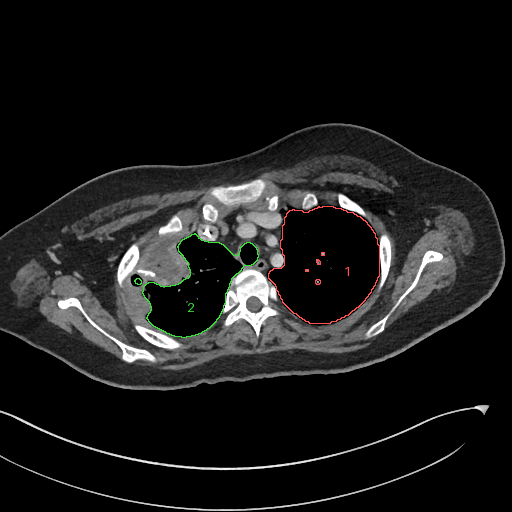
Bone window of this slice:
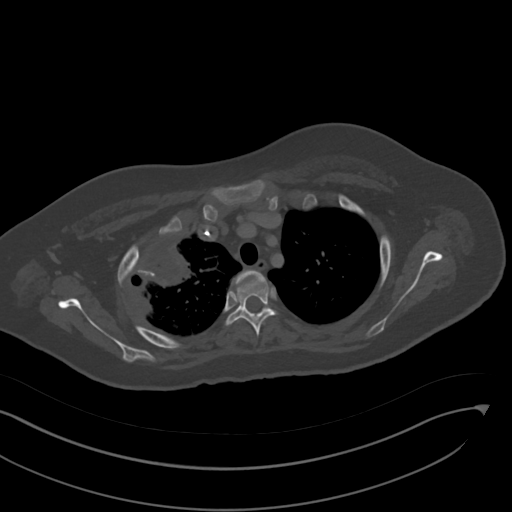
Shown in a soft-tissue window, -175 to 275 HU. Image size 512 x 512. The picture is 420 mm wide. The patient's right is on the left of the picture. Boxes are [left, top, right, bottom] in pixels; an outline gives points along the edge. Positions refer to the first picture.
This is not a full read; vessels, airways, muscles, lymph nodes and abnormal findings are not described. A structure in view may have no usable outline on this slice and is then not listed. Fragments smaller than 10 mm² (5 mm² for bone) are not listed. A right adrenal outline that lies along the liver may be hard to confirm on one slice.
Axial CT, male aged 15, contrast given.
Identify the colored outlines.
1: left lung
2: right lung
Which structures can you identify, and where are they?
- Spinal canal: [246, 296, 261, 311]
- Right lung: [134, 278, 141, 284]; outline 194,233 202,240 223,244 234,255 239,253 244,243 250,242 256,247 258,257 253,264 244,265 231,279 223,309 209,328 191,336 174,336 148,321 146,317 151,307 142,291 148,282 169,286 189,276 188,263 177,246 182,239; about 43.0 cm² on this slice
- Left lung: outline 318,206 333,206 360,216 375,233 379,245 379,276 371,292 348,315 330,323 309,323 293,313 282,302 275,285 268,278 270,270 284,264 280,240 286,213 292,209 307,212; about 67.1 cm² on this slice
- Esophagus: [256, 260, 266, 271]
- Skeleton: outline 72,297 78,300 83,311 87,314 87,316 104,332 107,332 113,338 127,346 139,350 145,350 153,357 153,359 151,360 144,357 136,358 132,361 124,359 122,357 123,351 119,345 110,337 92,325 80,309 74,305 71,305 66,308 61,308 58,305 58,302 60,300 65,300; outline 132,246 135,246 137,248 139,256 131,271 123,278 120,283 118,281 118,269 123,257; outline 136,326 141,326 160,333 170,338 178,345 173,348 160,347 148,341 141,335 137,330; outline 175,217 178,218 181,228 177,231 168,231 160,233 160,229 168,225; [203, 205, 217, 220]; outline 259,180 263,183 263,187 260,193 255,196 246,196 241,201 223,201 213,193 216,189 227,189 230,187 242,186 244,184 251,184; outline 246,270 255,270 259,272 265,278 267,286 270,289 274,288 275,297 274,298 269,294 267,296 267,306 276,313 274,315 269,315 260,324 259,333 257,334 253,326 242,317 227,325 225,322 228,316 240,304 238,301 225,311 226,297 229,291 234,293 237,292 235,279 239,274 with a hole 251,295 257,296 265,305 262,310 256,314 250,312 245,306 245,301; [270, 196, 277, 209]; [302, 194, 317, 209]; outline 340,195 344,196 356,204 363,211 363,213 362,214 355,210 341,206 339,202; outline 430,250 440,253 442,255 442,258 438,261 428,262 423,267 416,284 404,296 405,300 400,305 397,306 390,314 390,316 385,320 383,324 383,329 379,331 373,338 366,339 364,337 364,330 369,330 389,313 390,308 394,306 394,304 400,299 413,283 420,268 424,254; [380, 236, 390, 285]
- Outer skin contour: outline 328,123 352,124 378,132 419,156 465,176 485,193 497,217 505,261 494,290 474,310 396,355 350,371 220,381 178,389 127,389 109,385 0,330 1,234 81,184 113,170 148,164 183,166 219,162 258,150 303,128